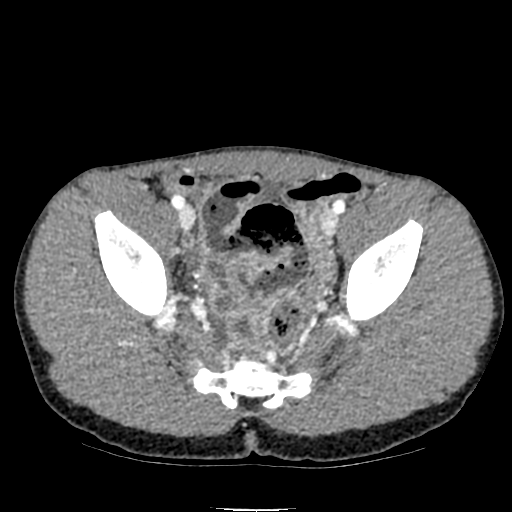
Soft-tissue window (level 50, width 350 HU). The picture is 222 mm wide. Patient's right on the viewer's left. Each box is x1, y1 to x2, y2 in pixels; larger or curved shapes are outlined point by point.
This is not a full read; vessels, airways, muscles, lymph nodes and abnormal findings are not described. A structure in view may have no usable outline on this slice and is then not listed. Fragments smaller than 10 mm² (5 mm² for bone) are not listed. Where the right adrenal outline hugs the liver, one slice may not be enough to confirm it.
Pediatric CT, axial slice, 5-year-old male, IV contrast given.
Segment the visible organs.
- Large intestine: x1=161 y1=172 x2=198 y2=197; outline [338, 172, 356, 175, 364, 186, 356, 195, 336, 199, 319, 212, 319, 230, 335, 258, 335, 274, 315, 305, 295, 349, 280, 355, 270, 344, 272, 312, 280, 299, 308, 280, 314, 268, 312, 248, 302, 224, 283, 203, 280, 195, 293, 184, 329, 178]
- Small intestine: outline [227, 176, 256, 176, 281, 184, 278, 200, 295, 216, 311, 251, 312, 266, 305, 279, 282, 294, 270, 309, 244, 304, 230, 308, 221, 317, 214, 317, 210, 314, 200, 284, 198, 216, 194, 202, 202, 180]
- Rectum: x1=224 y1=307 x2=269 y2=350
- Skeleton: outline [108, 210, 144, 240, 162, 261, 166, 277, 166, 297, 163, 305, 167, 307, 158, 314, 148, 315, 138, 311, 127, 303, 109, 282, 103, 268, 95, 228, 96, 216]; outline [241, 360, 262, 364, 267, 371, 285, 377, 303, 372, 309, 374, 311, 378, 310, 390, 301, 397, 286, 396, 281, 404, 274, 408, 266, 407, 263, 404, 274, 396, 273, 393, 252, 396, 231, 391, 229, 393, 235, 399, 236, 406, 230, 408, 223, 403, 219, 394, 215, 392, 203, 393, 194, 386, 193, 379, 201, 368, 215, 373, 223, 373, 232, 370, 235, 364]; outline [411, 219, 421, 226, 422, 235, 408, 282, 400, 294, 381, 312, 364, 320, 352, 319, 345, 296, 352, 264, 367, 249]
- Outer skin contour: outline [239, 145, 304, 149, 352, 164, 420, 176, 449, 192, 472, 216, 499, 275, 503, 314, 481, 375, 462, 405, 444, 423, 387, 451, 342, 461, 303, 462, 258, 457, 166, 459, 131, 453, 104, 443, 66, 421, 44, 398, 32, 374, 18, 330, 14, 281, 27, 236, 49, 200, 70, 180, 93, 168]